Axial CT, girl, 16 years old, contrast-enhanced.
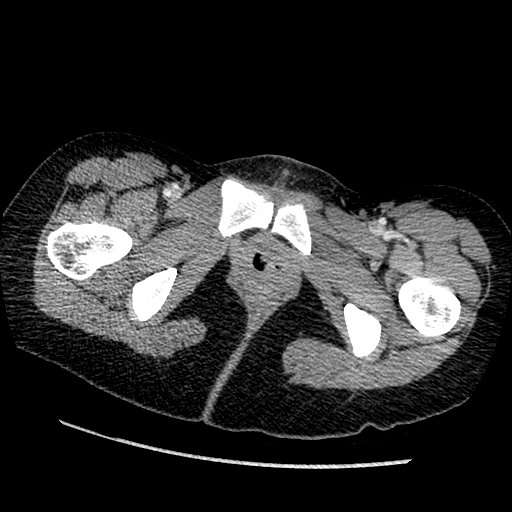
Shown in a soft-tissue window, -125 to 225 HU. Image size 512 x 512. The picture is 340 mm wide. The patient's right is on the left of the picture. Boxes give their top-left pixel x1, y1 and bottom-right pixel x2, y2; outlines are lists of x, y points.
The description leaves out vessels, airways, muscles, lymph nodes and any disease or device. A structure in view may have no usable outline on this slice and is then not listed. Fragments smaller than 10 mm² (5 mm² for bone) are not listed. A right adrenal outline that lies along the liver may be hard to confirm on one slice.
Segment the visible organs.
- Rectum: x1=240 y1=278 x2=285 y2=317
- Uterus and cervix: x1=238 y1=235 x2=292 y2=284
- Right proximal femur: outline [67, 223, 102, 225, 123, 230, 131, 239, 131, 247, 122, 257, 98, 266, 89, 276, 74, 279, 54, 265, 49, 257, 47, 247, 48, 236]
- Left proximal femur: outline [418, 278, 450, 292, 459, 302, 459, 315, 454, 324, 444, 333, 428, 334, 421, 332, 412, 324, 400, 305, 398, 294, 401, 287, 406, 282]
- Other bones: x1=132 y1=268 x2=175 y2=320; x1=219 y1=180 x2=273 y2=235; x1=273 y1=205 x2=311 y2=253; x1=344 y1=304 x2=380 y2=356; x1=426 y1=278 x2=432 y2=283
- Outer skin contour: outline [96, 132, 135, 134, 206, 163, 262, 154, 286, 156, 320, 168, 360, 192, 441, 184, 460, 188, 482, 199, 510, 228, 510, 296, 491, 354, 469, 395, 449, 411, 410, 425, 387, 430, 368, 427, 370, 429, 366, 431, 340, 439, 295, 441, 262, 433, 225, 431, 203, 423, 159, 415, 113, 397, 25, 351, 14, 337, 1, 296, 1, 216, 25, 181, 47, 157, 71, 140]